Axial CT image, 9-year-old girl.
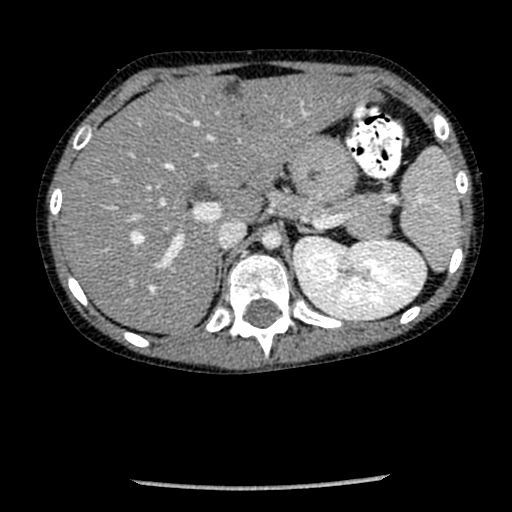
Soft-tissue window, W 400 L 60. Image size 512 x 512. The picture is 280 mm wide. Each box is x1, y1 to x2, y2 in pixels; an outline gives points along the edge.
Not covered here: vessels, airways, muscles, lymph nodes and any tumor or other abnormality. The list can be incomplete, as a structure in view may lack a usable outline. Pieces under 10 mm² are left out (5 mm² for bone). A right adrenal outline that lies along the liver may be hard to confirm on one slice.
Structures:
[{"structure": "spinal canal", "location": ["x1=246 y1=299 x2=277 y2=326"]},
{"structure": "liver", "location": ["outline [222, 74, 241, 79, 328, 74, 371, 86, 385, 99, 357, 101, 336, 121, 299, 139, 289, 149, 274, 181, 263, 193, 255, 220, 250, 223, 229, 220, 218, 227, 213, 294, 207, 309, 195, 324, 174, 333, 133, 327, 102, 311, 84, 292, 68, 265, 60, 239, 61, 207, 68, 175, 77, 156, 92, 137, 136, 99, 173, 82]"]},
{"structure": "spleen", "location": ["outline [431, 145, 438, 146, 449, 162, 461, 220, 457, 243, 447, 265, 441, 271, 432, 269, 423, 253, 404, 233, 400, 223, 405, 206, 400, 189, 402, 178, 420, 153]"]},
{"structure": "stomach", "location": ["outline [315, 134, 337, 139, 355, 164, 357, 178, 353, 190, 339, 201, 326, 203, 306, 197, 298, 191, 292, 180, 289, 169, 290, 152, 299, 141]"]},
{"structure": "pancreas", "location": ["outline [271, 189, 278, 189, 321, 204, 335, 204, 357, 194, 375, 193, 392, 205, 388, 216, 393, 227, 391, 232, 384, 237, 360, 239, 353, 237, 345, 227, 345, 224, 354, 215, 350, 211, 320, 216, 302, 215, 297, 219, 282, 217, 276, 213, 275, 205, 266, 195]"]},
{"structure": "large intestine", "location": ["outline [358, 103, 372, 104, 393, 119, 402, 121, 403, 136, 399, 166, 396, 172, 387, 179, 377, 179, 366, 174, 346, 145, 346, 135, 353, 125, 352, 111]"]},
{"structure": "right adrenal gland", "location": ["x1=215 y1=252 x2=223 y2=292"]},
{"structure": "left adrenal gland", "location": ["x1=296 y1=224 x2=323 y2=232"]},
{"structure": "left kidney", "location": ["outline [306, 236, 326, 238, 346, 247, 372, 240, 404, 243, 423, 258, 426, 266, 424, 282, 408, 303, 382, 317, 367, 320, 336, 317, 312, 303, 298, 283, 293, 253, 297, 242]"]},
{"structure": "skeleton", "location": ["x1=50 y1=189 x2=62 y2=213", "x1=68 y1=278 x2=86 y2=304", "x1=74 y1=124 x2=91 y2=149", "x1=124 y1=332 x2=148 y2=347", "x1=206 y1=309 x2=229 y2=331", "outline [252, 256, 267, 256, 274, 259, 283, 268, 288, 285, 288, 315, 292, 323, 287, 326, 285, 331, 273, 335, 267, 355, 254, 335, 244, 337, 239, 333, 233, 335, 230, 332, 235, 320, 234, 309, 230, 302, 230, 276, 241, 261] with a hole [258, 297, 269, 298, 283, 312, 280, 318, 264, 329, 254, 327, 241, 318, 245, 306, 251, 299]", "outline [299, 301, 302, 301, 309, 310, 320, 315, 338, 320, 341, 324, 337, 327, 325, 328, 302, 320, 295, 316, 293, 311, 297, 302]", "x1=400 y1=307 x2=419 y2=323", "x1=434 y1=115 x2=448 y2=139", "x1=449 y1=249 x2=462 y2=272", "x1=456 y1=172 x2=467 y2=193"]},
{"structure": "outer skin contour", "location": ["outline [264, 48, 353, 50, 382, 56, 413, 74, 454, 115, 478, 165, 484, 208, 479, 254, 462, 297, 445, 318, 409, 341, 366, 355, 277, 371, 233, 375, 182, 371, 128, 359, 96, 345, 78, 331, 62, 309, 46, 274, 38, 244, 38, 190, 53, 149, 102, 86, 119, 69, 138, 58, 166, 51]"]}]